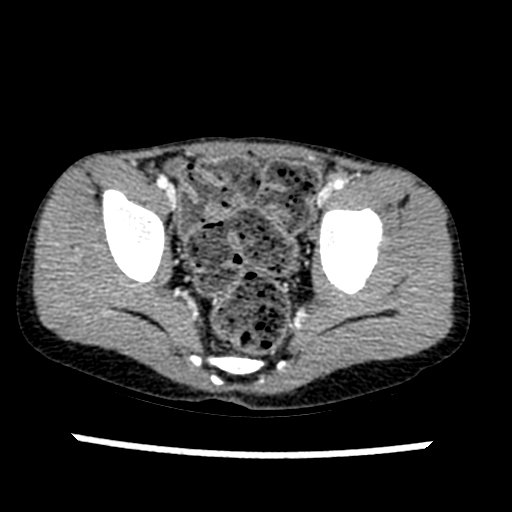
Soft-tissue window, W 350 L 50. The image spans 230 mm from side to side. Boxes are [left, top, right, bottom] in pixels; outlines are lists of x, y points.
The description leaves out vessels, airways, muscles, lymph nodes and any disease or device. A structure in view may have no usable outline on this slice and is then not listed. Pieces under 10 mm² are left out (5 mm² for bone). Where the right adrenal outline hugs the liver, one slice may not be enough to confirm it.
Axial CT, 6-year-old male, with intravenous and oral contrast.
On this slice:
- Small intestine: outline 223,154 246,154 257,161 262,175 257,192 250,200 201,221 185,237 180,238 176,230 178,182 164,168 164,161 176,156 205,157
- Large intestine: outline 278,158 306,162 321,173 315,194 317,214 295,234 298,251 292,270 285,276 277,276 248,266 221,292 212,296 202,295 194,287 188,269 188,236 202,222 254,201 261,191 269,162
- Rectum: outline 246,270 258,271 276,280 283,287 289,303 285,333 279,344 263,355 245,353 221,340 213,332 209,322 211,310
- Bones: outline 110,189 121,192 128,201 152,212 163,227 164,243 160,262 155,273 146,282 139,282 124,273 110,250 103,218 103,195; [210, 357, 262, 373]; outline 366,208 369,208 381,223 381,240 376,247 376,262 363,286 349,294 335,286 323,270 320,230 324,216 329,211 335,209 358,211
- Skin surface: outline 206,136 263,136 328,146 398,165 427,183 443,200 453,218 463,257 470,317 465,337 457,349 441,362 394,387 338,403 283,411 256,411 217,402 179,402 152,397 80,373 39,353 21,331 16,312 16,288 28,230 39,204 55,180 71,164 95,152